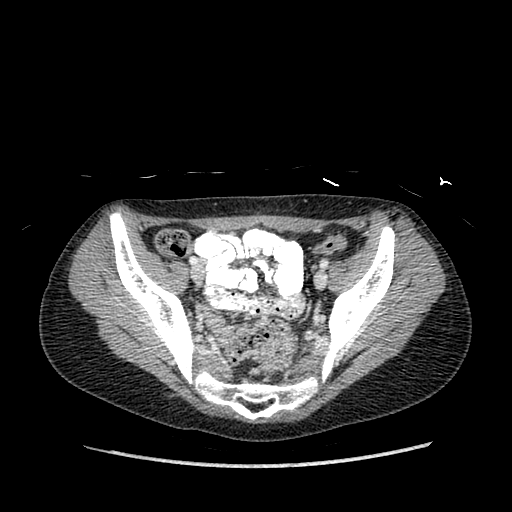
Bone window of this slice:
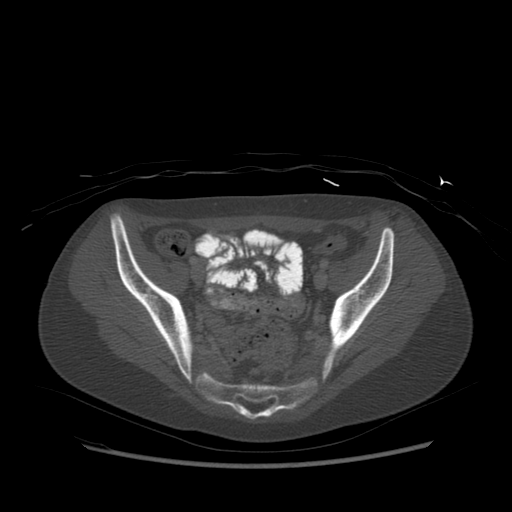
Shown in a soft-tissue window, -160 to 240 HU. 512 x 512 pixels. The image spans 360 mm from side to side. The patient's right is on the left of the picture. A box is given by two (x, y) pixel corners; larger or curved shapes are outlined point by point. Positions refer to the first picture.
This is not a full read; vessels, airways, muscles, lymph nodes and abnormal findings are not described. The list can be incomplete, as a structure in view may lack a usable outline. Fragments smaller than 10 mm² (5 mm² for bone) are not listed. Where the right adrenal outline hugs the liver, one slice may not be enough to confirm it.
Transverse CT slice, 13 y, female, with intravenous and oral contrast.
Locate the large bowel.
At (155, 228)-(191, 258); outline (299, 294) (305, 298) (304, 309) (298, 316) (288, 320) (295, 349) (289, 359) (277, 363) (257, 363) (245, 359) (239, 364) (232, 364) (207, 329) (202, 317) (201, 306) (205, 304) (232, 324) (248, 322) (256, 319) (251, 314) (257, 296) (266, 295) (287, 301); (313, 236)-(346, 255).
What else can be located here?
- Small bowel: outline (250, 229) (265, 230) (283, 239) (295, 240) (300, 245) (303, 254) (302, 287) (283, 298) (274, 283) (264, 280) (263, 272) (250, 257) (238, 258) (229, 264) (232, 268) (248, 267) (257, 275) (258, 288) (242, 292) (252, 300) (253, 308) (246, 313) (214, 307) (203, 296) (207, 260) (196, 254) (194, 242) (205, 233) (241, 236)
- Bone: outline (115, 213) (118, 213) (124, 222) (133, 254) (144, 273) (180, 301) (193, 346) (191, 383) (181, 372) (175, 357) (157, 333) (143, 306) (121, 282) (110, 228) (110, 217); outline (200, 372) (206, 372) (219, 382) (231, 385) (246, 383) (286, 386) (314, 378) (317, 383) (317, 391) (291, 410) (281, 409) (270, 416) (259, 416) (251, 419) (228, 405) (217, 404) (207, 399) (196, 386) (195, 380) with a hole (241, 397) (251, 401) (261, 401) (274, 397) (276, 401) (268, 408) (253, 414) (237, 402); outline (386, 226) (394, 233) (394, 258) (389, 286) (384, 296) (353, 335) (335, 352) (332, 367) (323, 380) (323, 363) (331, 343) (329, 318) (334, 302) (340, 294) (352, 288) (369, 269) (377, 251) (381, 231)
- Body surface (skin): outline (287, 194) (342, 194) (399, 202) (416, 213) (442, 245) (465, 291) (471, 314) (471, 338) (457, 372) (432, 396) (383, 417) (296, 439) (238, 441) (201, 431) (173, 429) (114, 407) (75, 387) (51, 365) (42, 348) (38, 329) (42, 296) (64, 247) (84, 221) (100, 207) (125, 198) (179, 200)